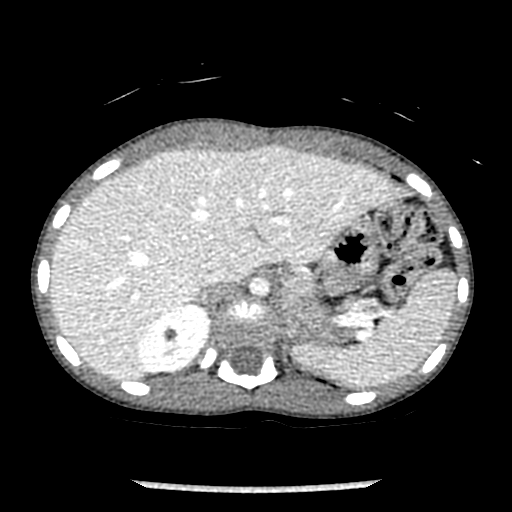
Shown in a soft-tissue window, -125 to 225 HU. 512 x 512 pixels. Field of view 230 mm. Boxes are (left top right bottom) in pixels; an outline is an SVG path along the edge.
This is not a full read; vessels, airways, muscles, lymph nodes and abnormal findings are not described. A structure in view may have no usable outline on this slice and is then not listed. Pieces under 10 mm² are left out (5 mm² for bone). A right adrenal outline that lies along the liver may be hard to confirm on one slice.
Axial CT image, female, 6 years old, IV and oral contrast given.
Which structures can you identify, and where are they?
| Structure | Location |
|---|---|
| Liver | outline M266 147L292 148L358 164L390 178L411 194L386 199L363 211L310 263L267 262L240 277L215 282L167 312L145 339L141 354L142 370L137 377L121 379L93 367L62 336L52 306L53 259L60 234L71 213L100 184L154 154L166 151L241 152Z |
| Right kidney | outline M187 305H197L207 314L208 332L198 352L185 366L179 369L170 371L147 369L142 363L141 354L149 332L158 320L167 313Z |
| Spinal canal | (232 347 260 375) |
| Stomach | outline M362 215H369L376 226L377 275L362 290L336 297L329 305L332 319L348 327L353 339L345 343H294L286 335L276 309V273L284 265H306L321 258L337 237Z |
| Spleen | outline M433 270H449L455 275L456 288L449 317L429 353L406 373L381 385L350 388L294 360L292 349L296 344L354 346L366 340L403 306L414 283Z |
| Large intestine | outline M400 202L415 204L433 216L442 235L439 245L442 259L411 286L399 303L389 305L380 292V278L385 261L380 250L374 216L379 206Z |
| Bones | (37 260 50 292); (53 205 70 227); (57 337 80 365); (93 160 119 179); (122 381 148 395); (201 348 216 368); outline M269 357L271 358L276 372L275 376L271 380L265 383L258 384L251 388H247L239 384L228 382L218 375L219 368L222 362L225 361L237 375L246 374L249 376H257L261 372L264 362Z; (235 302 258 317); (347 391 374 404); (406 174 431 196); (423 344 445 372); (449 227 462 247); (457 278 468 301) |
| Skin surface | outline M188 118H225L266 126L315 125L349 130L387 145L431 178L465 232L473 266V297L467 321L451 356L429 383L392 406L351 418L301 419L266 413L189 417L122 407L89 391L66 372L44 339L32 302V260L44 222L65 189L97 159L146 130Z |